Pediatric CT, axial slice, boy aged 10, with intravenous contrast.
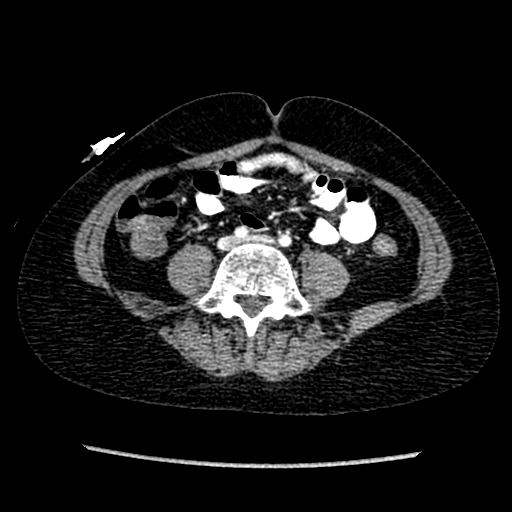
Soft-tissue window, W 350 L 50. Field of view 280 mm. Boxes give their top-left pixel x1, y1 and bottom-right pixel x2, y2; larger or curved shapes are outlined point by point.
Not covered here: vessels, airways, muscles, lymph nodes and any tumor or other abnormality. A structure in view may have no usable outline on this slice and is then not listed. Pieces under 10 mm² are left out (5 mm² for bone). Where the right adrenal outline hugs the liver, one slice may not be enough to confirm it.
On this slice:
| Structure | Location |
|---|---|
| Small intestine | outline [266, 150, 288, 154, 318, 172, 341, 179, 346, 185, 357, 185, 367, 190, 375, 217, 371, 237, 358, 243, 342, 240, 325, 244, 315, 241, 311, 234, 316, 220, 323, 218, 334, 226, 341, 210, 338, 204, 330, 213, 314, 205, 310, 201, 312, 187, 300, 175, 289, 174, 267, 181, 247, 194, 224, 189, 219, 197, 224, 210, 211, 215, 200, 212, 191, 184, 195, 172, 215, 169, 224, 162]; x1=238 y1=212 x2=267 y2=231 |
| Large intestine | outline [166, 176, 175, 180, 182, 215, 166, 231, 165, 250, 154, 259, 138, 259, 128, 248, 130, 235, 122, 233, 116, 225, 116, 213, 130, 195, 141, 192, 154, 179]; x1=373 y1=234 x2=397 y2=259 |
| Skeleton | x1=97 y1=144 x2=108 y2=154; outline [244, 244, 262, 244, 280, 252, 290, 266, 299, 294, 309, 302, 307, 313, 285, 313, 279, 319, 265, 316, 249, 335, 244, 321, 238, 315, 225, 317, 218, 310, 211, 312, 199, 306, 200, 299, 212, 287, 224, 258, 233, 248] with a hole [237, 293, 270, 295, 273, 302, 250, 318, 232, 299] |
| Outer skin contour | outline [227, 92, 252, 94, 272, 105, 304, 96, 330, 98, 348, 104, 393, 131, 452, 190, 486, 242, 499, 289, 495, 342, 485, 363, 472, 378, 445, 393, 398, 407, 328, 416, 289, 416, 202, 411, 120, 399, 71, 383, 39, 360, 28, 345, 18, 318, 20, 268, 30, 239, 45, 214, 90, 165, 90, 162, 78, 164, 91, 149, 88, 145, 125, 131, 125, 135, 105, 154, 173, 108, 197, 98] |